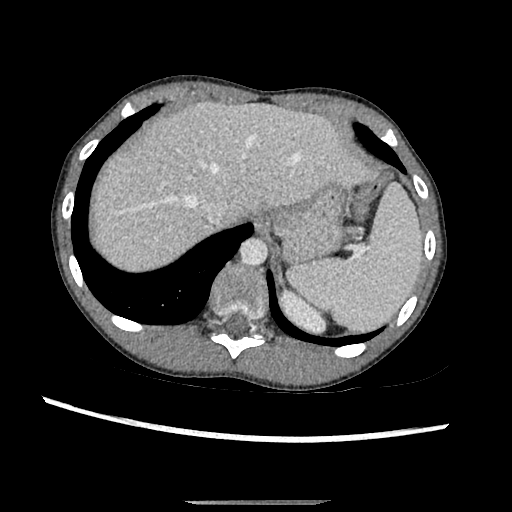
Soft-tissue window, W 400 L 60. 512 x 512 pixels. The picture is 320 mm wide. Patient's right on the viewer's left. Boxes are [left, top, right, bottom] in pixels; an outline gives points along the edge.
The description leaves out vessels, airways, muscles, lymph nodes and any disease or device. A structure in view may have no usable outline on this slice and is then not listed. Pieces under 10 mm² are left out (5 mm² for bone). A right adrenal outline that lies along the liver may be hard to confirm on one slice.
Pediatric CT, axial slice, boy aged 10, contrast-enhanced.
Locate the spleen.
Outline 391,182 401,185 417,215 421,237 419,270 407,297 388,320 374,329 355,331 337,323 328,310 320,309 297,291 285,273 294,264 325,258 356,260 361,257 370,243 378,205.
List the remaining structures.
- Vertebral canal: outline 233,313 244,314 248,319 248,329 242,335 232,335 228,333 225,328 226,318
- Right lung: outline 154,105 157,110 143,119 103,160 95,174 87,202 87,241 91,249 120,272 146,274 167,268 211,236 243,224 252,226 251,234 239,243 216,273 199,312 180,323 143,323 111,311 88,286 72,242 74,199 88,157 123,120
- Left lung: outline 268,276 272,278 273,289 275,292 275,301 277,303 277,307 281,315 298,330 310,336 316,336 319,338 345,338 347,336 361,336 370,334 370,337 365,340 358,341 356,343 346,343 344,345 325,345 323,343 315,343 313,341 299,339 287,333 276,322 270,310 270,290; outline 355,125 361,125 368,128 377,138 385,143 395,153 403,168 399,169 395,165 385,161 379,155 371,151 358,136 355,129
- Liver: outline 200,101 272,104 318,114 333,124 354,154 381,172 372,179 346,186 338,183 327,185 294,203 259,209 203,237 159,267 142,271 120,268 109,261 92,241 92,207 100,176 111,158 151,122
- Stomach: outline 333,186 342,187 345,193 342,244 337,250 325,255 292,263 284,262 280,239 271,226 272,214 277,209 295,206
- Large bowel: outline 388,170 393,172 394,176 372,201 369,208 368,219 364,223 360,224 352,222 351,205 354,192 358,185 364,182 374,180 384,171
- Left adrenal: [276, 257, 286, 288]
- Left kidney: outline 282,290 293,291 324,316 326,320 326,326 323,332 320,334 309,333 297,326 285,316 280,307 278,295
- Bone: [62, 192, 73, 218]; outline 70,256 73,256 75,258 81,272 82,284 80,286 76,283 69,268; [79, 139, 97, 159]; outline 113,316 119,316 135,322 141,326 141,329 137,331 128,331 121,329 112,321; [122, 103, 134, 116]; outline 223,333 226,334 232,340 238,340 243,337 249,338 258,335 261,336 260,338 264,341 258,346 247,347 243,349 233,358 230,355 228,349 224,345 215,342 211,338 213,335 216,336; outline 351,344 363,344 365,347 359,354 353,357 342,357 336,354 336,349; [382, 129, 397, 145]; outline 413,296 416,298 416,303 412,312 403,323 398,325 397,319 400,310 403,305; [413, 175, 427, 198]; outline 429,231 433,233 435,239 435,249 430,259 428,259 426,256 423,248 426,234
- Body surface (skin): outline 183,74 220,78 261,90 321,87 355,94 378,107 395,123 429,172 439,194 446,234 447,251 441,279 416,325 388,353 353,378 331,387 289,393 229,377 190,379 162,375 135,363 113,346 88,320 68,291 56,260 51,231 54,193 67,155 125,95 154,80